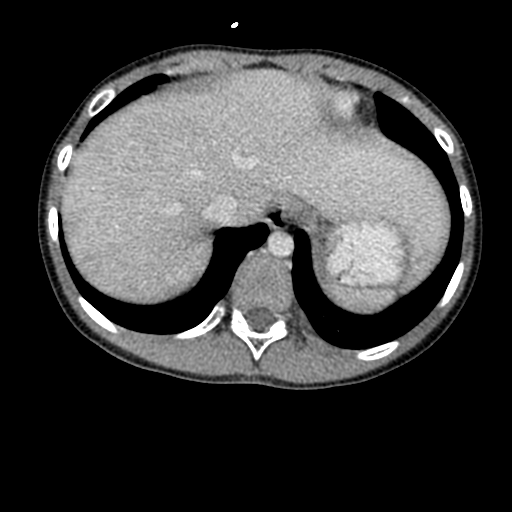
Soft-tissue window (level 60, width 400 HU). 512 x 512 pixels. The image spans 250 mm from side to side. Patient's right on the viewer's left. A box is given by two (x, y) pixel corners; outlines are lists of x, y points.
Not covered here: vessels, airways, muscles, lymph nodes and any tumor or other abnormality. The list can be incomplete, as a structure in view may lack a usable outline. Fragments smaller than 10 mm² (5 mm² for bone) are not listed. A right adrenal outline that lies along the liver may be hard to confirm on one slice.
Transverse CT slice, girl aged 7, with intravenous and oral contrast.
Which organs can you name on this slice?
Right lung, liver, spinal canal, esophagus, stomach, left lung, spleen and heart.
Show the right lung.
Outline (257, 223) (268, 227) (267, 238) (262, 245) (246, 254) (225, 296) (198, 324) (173, 334) (143, 333) (111, 321) (80, 294) (62, 255) (63, 243) (81, 276) (103, 294) (131, 304) (153, 305) (185, 293) (198, 282) (210, 261) (215, 233) (219, 229); outline (152, 74) (163, 74) (166, 77) (166, 80) (152, 91) (130, 101) (107, 116) (89, 132) (84, 132) (88, 122) (120, 92) (138, 80); 19.3 cm².
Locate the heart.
At (328, 84)-(359, 113); 1.6 cm².
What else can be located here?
- Liver: outline (252, 69) (280, 70) (314, 77) (338, 112) (370, 125) (415, 154) (429, 169) (447, 200) (450, 225) (440, 260) (419, 284) (409, 291) (399, 290) (411, 266) (412, 244) (407, 229) (395, 217) (380, 212) (333, 217) (306, 195) (289, 188) (270, 198) (259, 221) (213, 228) (211, 251) (200, 275) (187, 289) (169, 299) (154, 303) (124, 301) (99, 291) (81, 274) (64, 237) (61, 200) (70, 164) (88, 135) (114, 113) (160, 88); 129.7 cm²
- Spinal canal: (246, 305)-(273, 328)
- Esophagus: (266, 208)-(286, 228)
- Stomach: outline (297, 201) (310, 205) (330, 221) (372, 215) (393, 221) (405, 234) (409, 246) (403, 273) (391, 282) (366, 284) (345, 281) (323, 270) (316, 262) (310, 238) (287, 212) (287, 208); 15.1 cm²
- Left lung: outline (378, 92) (412, 114) (446, 154) (459, 191) (463, 231) (459, 259) (432, 309) (398, 337) (371, 347) (354, 349) (326, 341) (300, 306) (292, 281) (295, 233) (302, 230) (307, 236) (311, 269) (326, 298) (351, 314) (372, 316) (412, 292) (433, 273) (446, 252) (452, 227) (450, 204) (434, 171) (417, 154) (382, 131) (374, 99); 24.8 cm²
- Spleen: (325, 284)-(394, 313); 3.4 cm²
- Bones: (48, 207)-(57, 240); (57, 145)-(72, 169); outline (80, 298) (85, 300) (107, 319) (115, 328) (115, 331) (112, 332) (106, 329) (92, 319) (82, 307) (79, 301); (88, 89)-(114, 115); outline (216, 306) (223, 309) (223, 314) (215, 325) (204, 333) (197, 336) (191, 338) (179, 337) (180, 334) (196, 327) (204, 321); outline (235, 310) (237, 310) (241, 314) (248, 328) (253, 332) (264, 334) (268, 332) (275, 323) (282, 321) (286, 333) (279, 339) (270, 342) (263, 349) (259, 357) (256, 359) (247, 343) (237, 335) (231, 327) (232, 317); (358, 342)-(397, 360); (434, 128)-(453, 153); (442, 263)-(463, 304); (460, 186)-(471, 215)
- Skin surface: outline (188, 44) (316, 48) (355, 56) (381, 66) (411, 84) (448, 119) (461, 138) (473, 169) (481, 210) (481, 250) (475, 279) (463, 306) (427, 349) (406, 363) (359, 383) (323, 389) (283, 389) (250, 384) (203, 383) (143, 369) (103, 350) (72, 324) (50, 283) (38, 235) (38, 197) (50, 150) (87, 95) (107, 76) (147, 55)